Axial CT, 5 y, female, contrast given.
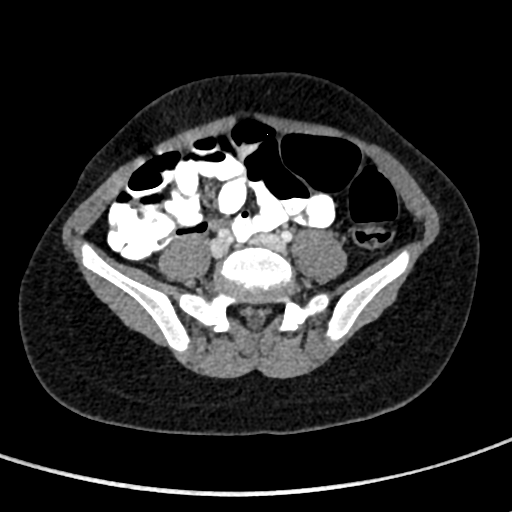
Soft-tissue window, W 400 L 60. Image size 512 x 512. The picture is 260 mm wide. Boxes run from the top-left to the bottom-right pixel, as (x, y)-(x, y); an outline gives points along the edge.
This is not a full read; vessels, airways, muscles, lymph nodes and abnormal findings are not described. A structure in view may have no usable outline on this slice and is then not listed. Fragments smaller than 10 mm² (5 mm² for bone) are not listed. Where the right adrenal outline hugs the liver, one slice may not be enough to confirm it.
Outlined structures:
- Large intestine: outline (122, 190) (136, 197) (162, 191) (165, 194) (163, 209) (179, 226) (192, 227) (208, 220) (210, 229) (199, 236) (177, 237) (144, 259) (123, 258) (108, 245) (108, 210) (112, 200); outline (290, 132) (352, 140) (362, 148) (364, 158) (389, 178) (399, 195) (399, 213) (395, 235) (387, 247) (372, 250) (354, 242) (346, 190) (336, 195) (322, 193) (285, 166) (279, 140); 30.5 cm²
- Small intestine: outline (244, 117) (271, 125) (277, 135) (277, 153) (282, 165) (314, 192) (333, 199) (336, 215) (330, 226) (313, 227) (286, 221) (273, 230) (257, 231) (245, 242) (239, 242) (232, 231) (216, 218) (205, 218) (192, 224) (179, 223) (164, 206) (168, 197) (164, 189) (134, 193) (127, 187) (129, 174) (146, 158) (216, 136); 36.9 cm²
- Bones: outline (85, 246) (92, 249) (102, 260) (121, 274) (166, 296) (187, 336) (187, 345) (184, 349) (175, 349) (168, 342) (152, 316) (133, 296) (84, 264) (82, 250); outline (185, 295) (197, 296) (208, 303) (221, 295) (229, 297) (231, 301) (225, 310) (228, 323) (227, 328) (223, 331) (218, 331) (212, 326) (202, 322) (185, 311) (180, 304) (181, 298); outline (251, 248) (269, 250) (284, 259) (290, 267) (291, 273) (289, 278) (286, 281) (264, 288) (247, 287) (226, 277) (222, 272) (222, 267) (226, 259) (234, 252); outline (318, 296) (325, 297) (327, 301) (322, 309) (307, 316) (293, 329) (284, 329) (282, 327) (284, 312) (288, 304) (292, 303) (301, 308) (305, 308) (314, 298); outline (401, 254) (407, 256) (407, 263) (403, 271) (371, 298) (343, 335) (335, 339) (332, 338) (328, 333) (329, 324) (336, 305) (343, 295) (385, 267)
- Skin surface: outline (267, 71) (313, 74) (353, 92) (436, 164) (463, 196) (478, 233) (479, 270) (469, 319) (451, 359) (424, 393) (395, 411) (357, 423) (295, 435) (162, 436) (106, 425) (71, 411) (41, 385) (30, 366) (20, 335) (20, 283) (44, 228) (89, 160) (149, 102) (181, 84) (200, 78)